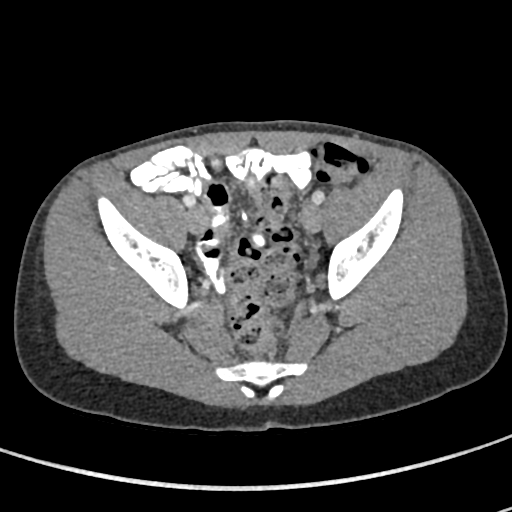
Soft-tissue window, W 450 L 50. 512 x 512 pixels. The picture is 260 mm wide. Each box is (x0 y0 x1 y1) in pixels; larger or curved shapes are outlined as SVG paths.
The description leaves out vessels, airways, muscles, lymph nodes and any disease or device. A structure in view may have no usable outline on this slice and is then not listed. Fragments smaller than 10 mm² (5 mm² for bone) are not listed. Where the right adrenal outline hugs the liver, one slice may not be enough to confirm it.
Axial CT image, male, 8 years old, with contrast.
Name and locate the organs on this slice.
Small intestine: outline M180 144L207 156H226L254 146L276 155L305 150L309 157L311 179L302 189L285 171L269 169L262 176L253 197L228 169L214 174L217 180L228 186L230 195L229 232L219 245L224 283L222 294L213 287L196 254L198 237L210 223V214L199 200L188 192L148 193L130 178V171L135 166L161 150Z; (240 208 247 221); (251 232 264 246)
Large intestine: outline M269 172L286 174L297 188L285 211V219L297 232L301 264L295 303L279 312L284 327L282 335L277 336L271 329L262 330L257 338L258 352L250 355L237 344L228 324L224 306L227 292L224 266L239 237H248L259 247L266 244L264 233L252 229L251 222L261 182Z; outline M321 141L334 142L361 154L368 161V170L362 177L349 183L322 185L312 173L310 158V148Z
Rectum: (259 331 276 351)
Skeleton: outline M102 197L106 198L142 235L172 250L179 258L187 282V300L182 308L167 302L115 250L108 239L99 213L98 200Z; outline M250 362H265L271 364H305L306 368L299 375H282L264 384H258L245 379L224 380L216 373V370L218 368L229 369Z; (241 386 253 397); (269 385 283 398); outline M395 189L402 193V209L399 226L392 242L385 253L350 291L334 299L328 286V268L334 248L363 227Z
Outer skin contour: outline M267 120L332 124L407 142L432 156L458 181L485 228L510 303V333L491 369L469 385L390 415L331 427L255 433L135 425L77 411L42 394L29 381L18 360L13 311L26 236L38 208L53 187L84 160L139 140L200 124Z